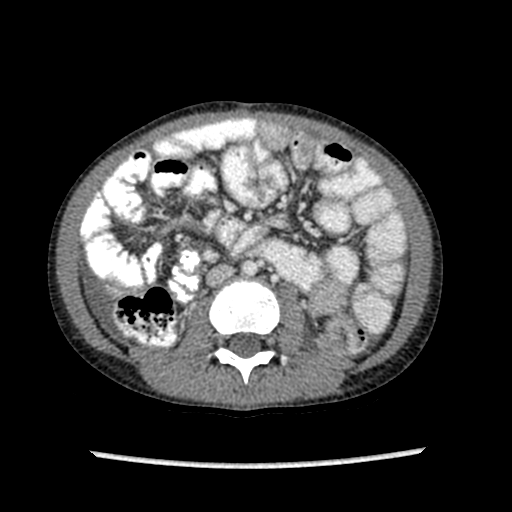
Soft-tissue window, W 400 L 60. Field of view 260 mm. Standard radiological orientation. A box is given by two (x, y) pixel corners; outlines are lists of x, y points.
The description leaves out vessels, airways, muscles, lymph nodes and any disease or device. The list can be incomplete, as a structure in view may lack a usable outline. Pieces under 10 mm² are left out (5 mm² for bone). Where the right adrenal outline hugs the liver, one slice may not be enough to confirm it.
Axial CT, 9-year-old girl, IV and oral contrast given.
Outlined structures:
- Small intestine: outline (242, 116) (266, 118) (335, 139) (370, 164) (392, 191) (403, 217) (408, 249) (403, 257) (406, 266) (404, 284) (390, 322) (381, 334) (372, 334) (349, 312) (329, 313) (319, 318) (310, 316) (306, 293) (280, 276) (268, 260) (225, 247) (201, 224) (205, 214) (214, 207) (250, 224) (282, 216) (290, 230) (270, 228) (268, 233) (271, 236) (318, 253) (337, 245) (351, 248) (360, 261) (357, 275) (362, 282) (367, 274) (364, 235) (368, 227) (355, 221) (351, 230) (339, 237) (331, 237) (320, 229) (312, 215) (312, 205) (322, 197) (317, 190) (320, 174) (311, 166) (302, 171) (296, 169) (289, 146) (275, 153) (287, 173) (289, 185) (271, 203) (258, 210) (238, 204) (225, 194) (221, 186) (214, 194) (187, 198) (176, 187) (168, 188) (165, 196) (161, 196) (153, 191) (147, 180) (136, 183) (135, 188) (146, 209) (145, 221) (133, 224) (113, 218) (110, 223) (116, 236) (137, 259) (150, 244) (157, 240) (161, 243) (157, 276) (150, 285) (114, 292) (89, 265) (80, 245) (80, 221) (88, 204) (122, 160) (144, 144) (176, 130); (167, 244)-(203, 305)
- Large intestine: outline (158, 283) (167, 289) (175, 306) (177, 340) (172, 347) (154, 347) (132, 339) (119, 330) (112, 317) (112, 306) (118, 298) (145, 290); (321, 314)-(368, 358)
- Bones: outline (236, 281) (257, 282) (269, 290) (279, 309) (279, 319) (269, 332) (262, 334) (254, 331) (236, 331) (222, 334) (211, 322) (209, 313) (216, 296) (224, 287); outline (220, 348) (227, 349) (237, 356) (245, 359) (250, 358) (258, 352) (264, 351) (271, 351) (273, 352) (273, 355) (267, 363) (260, 363) (255, 365) (249, 372) (247, 382) (245, 382) (241, 372) (235, 366) (229, 363) (222, 363) (219, 360) (215, 353)
- Skin surface: outline (219, 100) (289, 103) (329, 114) (385, 147) (408, 170) (423, 192) (441, 242) (439, 307) (429, 337) (418, 355) (404, 371) (383, 386) (346, 401) (305, 407) (234, 411) (176, 405) (135, 393) (111, 380) (85, 361) (64, 336) (49, 295) (48, 246) (54, 220) (69, 189) (98, 155) (140, 126) (189, 105)